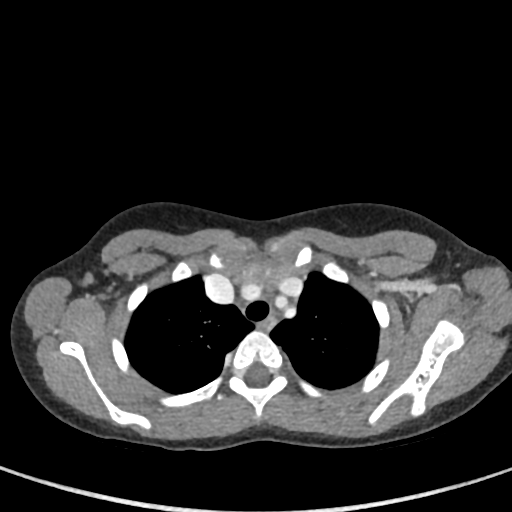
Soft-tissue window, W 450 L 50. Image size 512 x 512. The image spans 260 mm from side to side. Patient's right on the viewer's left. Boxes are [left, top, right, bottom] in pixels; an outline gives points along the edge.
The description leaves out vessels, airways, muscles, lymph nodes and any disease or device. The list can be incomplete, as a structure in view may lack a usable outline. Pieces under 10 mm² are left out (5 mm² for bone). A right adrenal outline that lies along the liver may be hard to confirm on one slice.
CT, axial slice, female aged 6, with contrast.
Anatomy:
[{"structure": "vertebral canal", "location": ["[244, 362, 273, 386]"]},
{"structure": "right lung", "location": ["outline 194,276 200,278 205,296 214,304 232,305 244,316 251,304 259,302 261,317 252,322 253,328 224,355 216,377 190,391 173,393 151,382 133,366 126,351 126,334 134,312 147,296"], "area": "area 25.5 cm²"},
{"structure": "left lung", "location": ["outline 314,273 343,284 358,294 368,304 377,323 377,346 370,367 358,379 339,387 322,387 303,377 285,349 270,334 281,322 297,316 300,297 308,277"], "area": "area 20.8 cm²"},
{"structure": "esophagus", "location": ["[260, 311, 277, 331]"]},
{"structure": "bone", "location": ["outline 70,341 75,342 81,346 87,366 92,377 109,401 122,411 137,414 144,417 150,424 148,428 143,427 137,423 119,423 112,418 109,410 90,381 81,362 76,357 69,354 65,354 60,350 60,345 63,342", "[112, 339, 128, 371]", "[128, 285, 147, 310]", "outline 219,378 220,380 217,384 215,391 208,398 204,398 199,401 195,401 182,406 169,406 162,401 163,399 172,396 193,392", "[172, 262, 191, 280]", "[210, 254, 221, 267]", "outline 234,376 238,377 248,388 265,388 278,376 284,377 286,380 286,384 263,405 260,415 257,415 254,405 244,396 239,394 230,387 230,379", "[233, 332, 281, 370]", "[295, 247, 311, 266]", "[302, 383, 319, 396]", "[323, 263, 347, 281]", "outline 385,360 388,361 388,366 381,381 369,391 364,391 363,387 367,376", "outline 443,320 458,328 463,335 463,343 446,356 439,375 425,396 423,411 414,415 411,412 414,396 410,393 403,393 394,399 380,416 371,423 369,418 374,410 416,368 420,361 424,344 438,323", "[372, 300, 389, 327]"]},
{"structure": "body surface (skin)", "location": ["outline 151,202 188,204 255,219 359,202 386,204 420,214 510,266 510,378 451,423 408,443 390,447 322,449 263,441 210,451 173,451 99,438 80,431 47,410 24,381 11,345 14,311 24,290 39,273 81,247 115,215"]}]